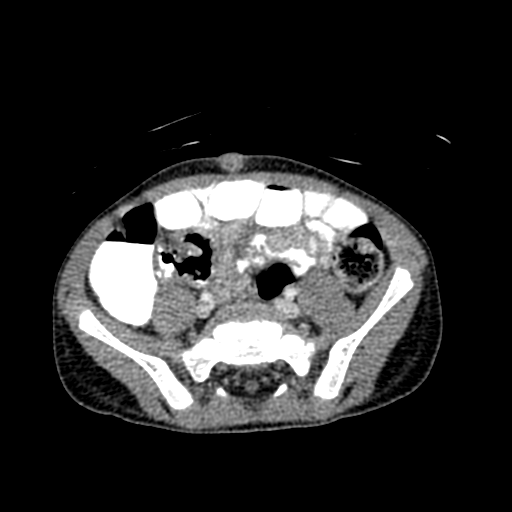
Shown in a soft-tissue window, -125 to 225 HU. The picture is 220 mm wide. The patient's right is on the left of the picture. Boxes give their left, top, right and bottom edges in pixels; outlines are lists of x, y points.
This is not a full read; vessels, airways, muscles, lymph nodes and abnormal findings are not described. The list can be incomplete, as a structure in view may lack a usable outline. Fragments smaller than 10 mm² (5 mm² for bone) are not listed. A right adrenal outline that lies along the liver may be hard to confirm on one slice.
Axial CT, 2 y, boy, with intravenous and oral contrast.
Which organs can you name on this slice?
Large intestine and small intestine.
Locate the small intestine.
Outline (236, 178) (272, 180) (336, 194) (359, 203) (370, 219) (356, 223) (345, 233) (330, 252) (328, 267) (315, 266) (298, 277) (288, 261) (275, 258) (253, 277) (253, 295) (218, 307) (211, 290) (218, 258) (215, 226) (197, 223) (168, 229) (160, 221) (155, 203) (171, 192).
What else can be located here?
- Large intestine: outline (146, 201) (152, 202) (155, 218) (166, 232) (177, 232) (187, 227) (211, 228) (215, 239) (215, 259) (208, 284) (204, 287) (191, 289) (175, 281) (158, 282) (149, 319) (143, 325) (136, 325) (120, 321) (106, 310) (90, 285) (88, 268) (117, 220) (130, 208); left=255, top=261, right=295, bottom=302; outline (368, 222) (374, 225) (381, 235) (385, 268) (368, 291) (355, 296) (349, 293) (334, 275) (331, 260) (334, 250) (345, 240) (348, 234) (357, 226)
- Bones: outline (85, 310) (89, 310) (115, 338) (128, 347) (143, 354) (161, 359) (190, 395) (191, 403) (180, 409) (171, 406) (153, 378) (133, 358) (81, 329) (79, 326) (79, 317); outline (254, 320) (275, 322) (281, 327) (283, 336) (295, 335) (305, 345) (313, 344) (313, 350) (307, 358) (309, 365) (303, 375) (299, 375) (284, 359) (277, 358) (273, 361) (242, 364) (218, 361) (202, 381) (194, 378) (183, 359) (184, 352) (191, 350) (204, 338) (212, 339) (213, 331) (219, 325); left=216, top=389, right=225, bottom=395; left=275, top=386, right=284, bottom=395; outline (399, 267) (409, 273) (412, 286) (378, 319) (355, 347) (337, 394) (331, 398) (323, 398) (316, 395) (314, 393) (315, 386) (327, 365) (331, 349) (338, 340) (357, 331) (369, 319) (383, 299) (395, 271)
- Skin surface: outline (222, 153) (280, 155) (319, 166) (385, 203) (421, 235) (435, 265) (442, 333) (433, 365) (413, 391) (378, 409) (323, 425) (214, 434) (181, 433) (139, 425) (90, 410) (68, 393) (54, 358) (52, 300) (58, 271) (70, 247) (99, 214) (157, 171) (183, 159)